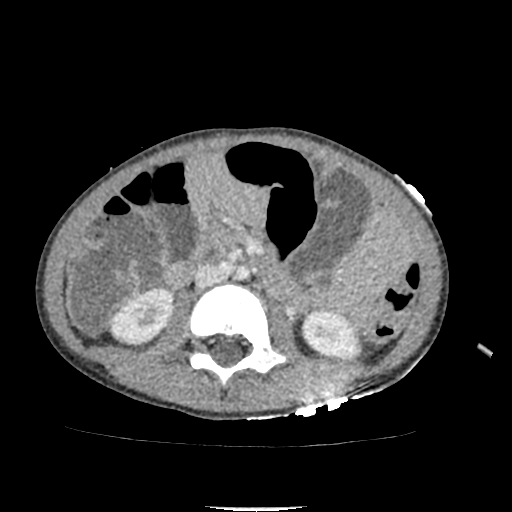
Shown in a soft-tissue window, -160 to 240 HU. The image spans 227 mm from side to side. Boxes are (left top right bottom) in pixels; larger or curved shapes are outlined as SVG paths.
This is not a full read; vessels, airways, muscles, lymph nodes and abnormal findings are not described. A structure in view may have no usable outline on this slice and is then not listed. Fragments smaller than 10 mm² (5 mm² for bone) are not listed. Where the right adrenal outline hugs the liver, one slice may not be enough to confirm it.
Pediatric CT, axial slice, 4-year-old male, IV contrast given.
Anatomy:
- Small intestine: outline M244 140L290 146L338 162L359 174L385 196L403 218L421 256L410 257L399 278L382 288L360 332L338 312L313 310L302 315L292 304L270 298L259 281L258 269L251 265L253 258L265 253L259 242L231 249L225 259L216 264L198 266L186 285L174 288L167 283V253L153 195L154 167L196 152H214Z
- Large intestine: outline M145 168L151 172V196L165 249L167 276L156 287L119 306L104 332L89 335L74 324L66 304V272L72 243L96 209L123 183Z; outline M413 258L420 262L422 273L415 303L409 318L402 330L392 340L381 344L374 343L365 334L368 316L381 292L386 287L400 280L408 262Z
- Right kidney: outline M156 289L166 290L172 297L171 312L164 326L150 339L141 343H129L118 339L110 327L116 312L133 299Z
- Left kidney: outline M314 312H332L347 320L359 340L361 347L359 355L354 358H341L324 354L311 347L302 333V323L308 315Z
- Skeleton: outline M225 285L246 289L259 300L267 322L269 345L273 351L284 356L285 360L265 372L249 367L236 370L224 383L214 371L192 367L191 357L196 353L207 354L219 366L230 368L252 352V343L241 333L230 335L216 332L196 335L190 328V319L204 294Z
- Outer skin contour: outline M205 129H291L312 133L365 156L418 192L443 245L448 293L435 339L406 374L379 391L308 414L216 420L159 407L119 393L82 373L58 352L42 326L36 304L38 265L54 226L84 191L120 164L170 138Z